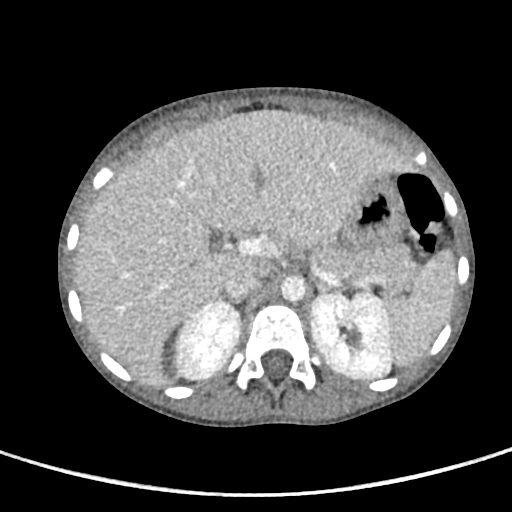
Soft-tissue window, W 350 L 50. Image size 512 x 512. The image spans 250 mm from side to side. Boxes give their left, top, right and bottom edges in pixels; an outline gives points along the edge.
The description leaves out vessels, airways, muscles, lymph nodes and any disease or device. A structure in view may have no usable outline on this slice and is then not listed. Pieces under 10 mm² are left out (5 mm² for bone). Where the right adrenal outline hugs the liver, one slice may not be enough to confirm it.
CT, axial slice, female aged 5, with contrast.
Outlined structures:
[{"structure": "spinal canal", "location": ["left=261, top=350, right=291, bottom=379"]},
{"structure": "liver", "location": ["outline (256, 111) (293, 112) (346, 126) (405, 153) (417, 163) (417, 168) (376, 173) (359, 191) (342, 228) (318, 245) (278, 241) (255, 230) (225, 232) (211, 229) (207, 237) (207, 249) (211, 254) (245, 254) (262, 259) (268, 266) (267, 272) (262, 276) (244, 274) (231, 279) (224, 286) (221, 297) (205, 301) (171, 327) (160, 349) (161, 369) (170, 381) (160, 386) (140, 383) (94, 338) (74, 281) (76, 249) (86, 216) (108, 185) (150, 150) (209, 122)"]},
{"structure": "spleen", "location": ["outline (445, 249) (449, 249) (453, 255) (455, 270) (454, 293) (449, 313) (424, 354) (410, 364) (397, 366) (392, 354) (388, 304) (394, 299) (406, 299) (412, 292) (420, 271)"]},
{"structure": "stomach", "location": ["outline (382, 173) (389, 176) (397, 194) (401, 214) (401, 233) (396, 240) (384, 245) (365, 250) (351, 249) (342, 240) (343, 230) (365, 187)"]},
{"structure": "pancreas", "location": ["outline (396, 244) (402, 244) (408, 248) (410, 258) (419, 265) (419, 269) (411, 289) (393, 297) (387, 292) (386, 279) (381, 273) (358, 279) (342, 277) (321, 266) (312, 253) (315, 248) (321, 246) (336, 246) (352, 252) (364, 253)"]},
{"structure": "large intestine", "location": ["outline (408, 172) (425, 174) (433, 181) (439, 191) (455, 235) (455, 243) (452, 247) (444, 247) (428, 258) (422, 258) (419, 255) (404, 226) (402, 205) (395, 178) (398, 174)"]},
{"structure": "right kidney", "location": ["outline (213, 301) (229, 303) (241, 317) (241, 332) (235, 351) (225, 366) (213, 376) (199, 380) (182, 378) (174, 367) (176, 335) (196, 310)"]},
{"structure": "left kidney", "location": ["outline (359, 291) (377, 296) (387, 310) (391, 369) (386, 376) (378, 379) (361, 380) (337, 373) (322, 359) (312, 336) (311, 305) (315, 298) (337, 292) (351, 301)"]},
{"structure": "skeleton", "location": ["left=67, top=225, right=78, bottom=249", "left=68, top=290, right=81, bottom=320", "left=93, top=168, right=112, bottom=188", "left=101, top=353, right=130, bottom=380", "left=165, top=387, right=192, bottom=398", "left=229, top=353, right=243, bottom=371", "outline (274, 305) (284, 306) (298, 317) (308, 348) (309, 365) (315, 380) (310, 388) (306, 387) (302, 380) (290, 375) (294, 359) (282, 347) (270, 348) (260, 356) (263, 369) (260, 377) (250, 377) (244, 388) (238, 384) (238, 376) (246, 361) (246, 347) (253, 322) (259, 312)", "left=370, top=378, right=396, bottom=391", "left=416, top=152, right=425, bottom=164", "left=431, top=325, right=450, bottom=353", "left=444, top=193, right=456, bottom=215", "left=458, top=257, right=468, bottom=282"]},
{"structure": "outer skin contour", "location": ["outline (265, 86) (319, 88) (363, 98) (397, 116) (425, 142) (455, 187) (467, 216) (475, 265) (471, 302) (461, 333) (443, 364) (421, 387) (390, 405) (354, 419) (324, 425) (213, 427) (193, 424) (154, 411) (126, 396) (107, 381) (85, 356) (70, 330) (60, 300) (60, 231) (68, 206) (87, 169) (103, 147) (129, 123) (155, 108) (189, 96)"]}]